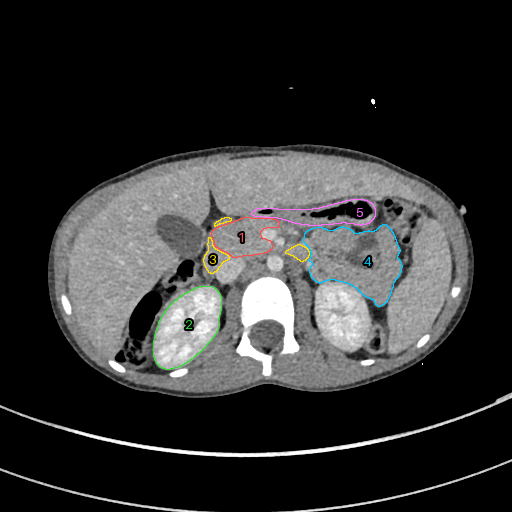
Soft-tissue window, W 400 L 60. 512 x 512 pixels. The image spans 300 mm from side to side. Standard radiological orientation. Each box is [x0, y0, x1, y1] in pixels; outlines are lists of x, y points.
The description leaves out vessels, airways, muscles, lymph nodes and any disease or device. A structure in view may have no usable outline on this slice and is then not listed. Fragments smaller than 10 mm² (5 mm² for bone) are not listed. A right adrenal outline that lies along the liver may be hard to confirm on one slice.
Transverse CT slice, male, 7 years old, contrast given.
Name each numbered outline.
1: pancreas
2: right kidney
3: duodenum
4: small intestine
5: stomach
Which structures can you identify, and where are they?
- Spinal canal: outline 262,320 275,321 281,327 282,331 280,338 273,345 262,345 258,343 254,337 254,326
- Liver: outline 276,156 326,160 372,170 405,184 424,202 393,195 352,195 304,204 257,206 241,214 229,214 218,207 210,190 209,209 201,222 180,211 160,211 152,221 154,235 178,258 132,308 113,356 108,358 101,354 82,331 69,294 70,255 78,234 87,222 119,193 150,177 199,164
- Gallbladder: outline 167,211 182,214 196,222 202,228 204,232 204,242 198,253 193,256 182,255 172,251 159,240 154,229 154,221 158,214
- Spleen: outline 429,219 434,219 441,225 448,245 450,278 447,292 430,326 406,348 390,352 388,305 393,293 412,268 414,242
- Stomach: outline 350,199 364,199 371,202 375,208 374,218 369,223 361,225 345,222 308,225 294,223 276,217 254,216 251,214 251,212 257,208 311,209
- Pancreas: outline 243,217 272,218 279,222 278,227 267,227 260,232 263,238 270,240 272,243 272,248 269,251 253,255 232,257 215,246 211,235 212,230 218,226
- Duodenum: outline 208,237 211,238 212,244 216,249 229,256 229,259 224,261 213,273 208,272 203,262 204,255 208,250; [214, 217, 231, 226]; [285, 244, 309, 261]
- Small intestine: outline 382,224 386,224 395,236 400,249 397,257 402,265 384,304 377,306 372,299 348,283 334,279 319,283 311,277 309,268 312,263 308,260 311,253 303,242 307,230 315,227 333,230 342,226 358,233 373,231
- Large intestine: outline 186,258 196,260 195,276 178,291 165,296 163,305 150,331 150,357 148,362 138,368 117,362 114,358 134,308 174,265; outline 377,323 381,326 385,334 386,346 382,352 375,354 368,351 365,346 370,336 372,327; outline 383,198 392,198 407,202 419,208 425,214 426,218 424,222 417,231 413,240 408,245 404,245 399,241 396,231 388,222 383,210 376,202 377,200
- Right kidney: outline 199,286 212,286 221,296 218,329 206,346 189,361 178,367 162,368 153,356 153,340 158,322 174,300
- Left kidney: outline 327,282 350,286 359,293 367,306 370,322 369,332 362,345 353,351 339,349 330,343 322,334 316,321 315,295 319,286
- Skeleton: [61, 296, 71, 314]; [109, 360, 125, 372]; [170, 368, 187, 377]; outline 262,277 277,278 289,290 293,305 293,337 299,347 293,353 282,353 285,329 277,320 269,318 253,323 249,327 247,337 254,349 271,356 271,372 269,375 262,373 263,365 260,360 250,356 242,356 236,351 244,333 241,315 244,292 252,282; [361, 359, 373, 365]; [417, 335, 429, 347]; [452, 287, 459, 296]
- Outer skin contour: outline 293,144 336,146 371,154 426,179 458,205 471,239 473,279 467,305 446,338 421,360 397,373 336,391 258,385 226,395 178,397 128,387 87,363 62,332 48,289 50,244 68,209 98,184 164,156 221,146